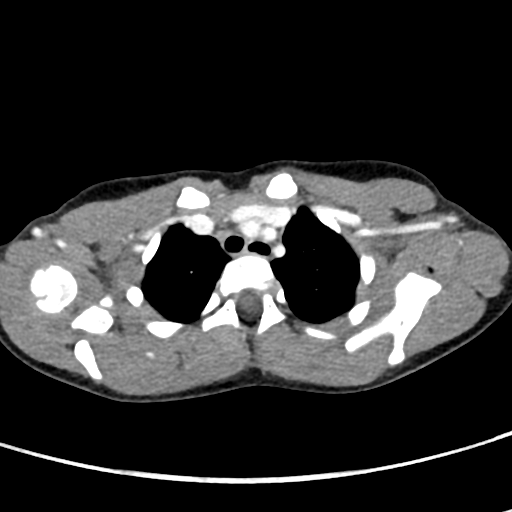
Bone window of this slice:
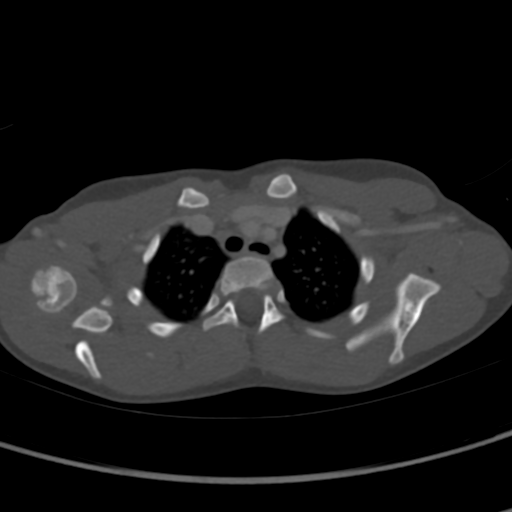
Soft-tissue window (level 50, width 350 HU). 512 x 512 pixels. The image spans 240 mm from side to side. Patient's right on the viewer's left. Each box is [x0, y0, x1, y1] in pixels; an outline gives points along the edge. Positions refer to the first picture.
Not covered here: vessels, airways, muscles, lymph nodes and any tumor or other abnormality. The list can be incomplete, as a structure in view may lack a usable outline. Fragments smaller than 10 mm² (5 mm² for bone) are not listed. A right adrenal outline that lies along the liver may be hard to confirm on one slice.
Pediatric CT, axial slice, 3-year-old girl, contrast given.
Outlined structures:
- Right lung: outline 175,225 181,225 197,236 213,238 227,257 207,302 198,315 189,321 176,321 166,317 149,301 143,290 147,267 166,233
- Thymus: outline 234,194 264,195 275,199 285,199 286,202 283,205 265,202 241,203 236,205 226,215 222,224 216,222 210,216 208,212 208,206 212,202 220,198
- Esophagus: [246, 239, 271, 257]
- Left lung: outline 302,206 341,235 359,263 359,280 352,306 323,323 304,321 292,312 271,267 272,261 285,253 284,230
- Bone: outline 52,265 59,266 69,272 76,283 75,296 58,312 47,312 42,310 36,303 38,300 45,299 46,296 37,296 31,290 31,281 35,273 38,270 45,271; outline 92,306 97,306 106,310 112,318 110,326 102,333 89,332 81,328 74,328 72,326 72,322 85,310; outline 80,340 85,340 88,343 94,356 97,368 101,375 100,378 93,377 75,356 74,349 76,344; [127, 286, 142, 306]; [141, 232, 160, 263]; [147, 321, 180, 337]; outline 185,187 192,187 202,192 207,196 209,203 206,206 196,208 187,208 179,206 177,204 177,201 182,190; outline 230,299 234,303 238,325 236,327 231,323 221,324 204,330 202,327 204,320 212,316; [203, 293, 219, 313]; outline 250,255 263,258 268,263 272,274 272,278 265,282 268,285 263,289 244,287 236,292 230,292 224,295 220,290 220,280 226,266 238,258; outline 265,294 271,296 275,306 283,315 283,318 259,333 258,328 264,309 263,297; outline 282,173 288,174 291,177 296,185 296,191 287,198 270,197 266,193 266,190 271,180; [278, 291, 285, 301]; [306, 328, 332, 338]; [315, 207, 340, 231]; outline 410,272 433,280 440,285 440,289 427,300 419,319 405,337 402,345 404,355 402,360 392,364 388,361 394,348 394,335 389,331 381,333 349,351 345,344 350,338 375,326 393,310 396,305 395,289; [349, 301, 369, 324]; [360, 255, 374, 283]
- Body surface (skin): outline 353,159 394,162 419,172 450,199 509,241 510,311 464,345 425,367 379,387 353,393 248,387 177,401 121,402 48,377 1,348 1,242 82,190 115,178 177,170 231,170 274,160